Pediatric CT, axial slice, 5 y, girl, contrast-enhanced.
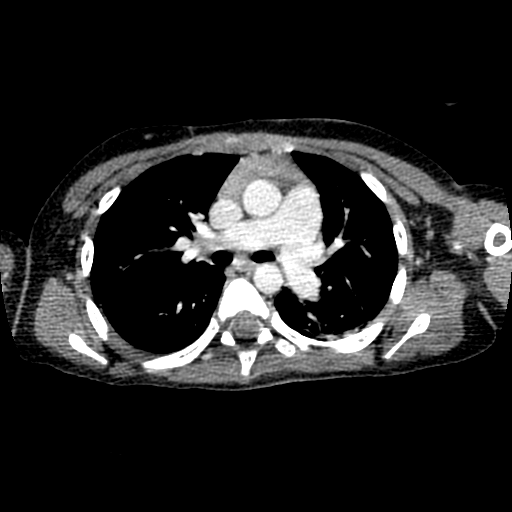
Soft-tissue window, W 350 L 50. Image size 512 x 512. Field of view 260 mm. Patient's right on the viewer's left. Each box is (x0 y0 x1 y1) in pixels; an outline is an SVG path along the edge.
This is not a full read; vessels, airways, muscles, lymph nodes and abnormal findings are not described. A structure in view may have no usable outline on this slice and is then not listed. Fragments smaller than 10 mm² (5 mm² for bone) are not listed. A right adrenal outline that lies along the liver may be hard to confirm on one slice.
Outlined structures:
| Label | Position |
|---|---|
| Right lung | outline M205 154L236 158L207 209L193 211L187 208L185 214L191 225L187 232L170 223L167 226L170 232H180L170 245L148 247L136 253L125 265L117 266L124 272L146 254L177 252L180 255L175 263L186 266L191 262H204L219 268L223 275L219 294L203 330L175 349L153 351L124 337L106 314L104 303L94 295V240L104 214L137 178L151 168L176 158Z with a hole M179 299L184 301V307L175 316L173 311Z; (213 252 230 263) |
| Thymus | outline M261 154H276L288 159L313 185L309 186L277 176L262 175L253 177L247 181L236 196L221 197L218 195L229 176L242 161L251 156Z |
| Spinal canal | (233 315 259 339) |
| Esophagus | (237 261 249 270) |
| Left lung | (276 291 307 327); outline M297 152L327 158L353 173L381 202L391 224L397 262L385 302L374 315L339 330L329 328L317 312L305 308L310 304L316 305L324 295V271L319 268L353 240L344 235L350 208H342L341 226L326 242L320 191L294 158Z with a hole M364 238V244L372 254L371 260L357 246Z |
| Bones | outline M72 333L79 336L90 349L102 357L106 362L103 363L90 355L75 349L68 340L70 334Z; (81 237 93 275); outline M88 300H90L94 304L104 319L106 324V337L104 339L99 337L89 318L87 311Z; (97 188 119 213); outline M212 318L217 323V331L192 360L179 366L157 369L153 368L152 371L148 370V368L145 365L146 362H150L158 358L181 351L195 342L206 331Z; outline M240 278L244 279L255 288L269 310V314L265 318L246 309L240 310L233 315L227 316L223 320L218 315L219 307L225 289L230 282Z; (221 332 234 345); (240 352 255 375); (258 328 271 343); outline M274 312H276L279 318L291 329L307 338L321 342L340 340L348 334L358 333L377 322L381 324V328L376 336L366 346L356 352H342L338 347L311 343L307 344L306 348L303 350L297 344L280 333L272 325L271 319Z; (277 340 295 356); (362 174 386 200); outline M423 313L429 316V323L427 327L422 332L414 334L407 338L389 357H385L386 354L407 333L414 320L420 314Z; (390 269 406 303); (393 221 407 254); (484 223 510 256) |
| Skin surface | outline M254 118H337L365 124L406 142L463 182L485 184L496 189L510 207L511 282L510 304L491 344L462 361L400 375L308 380L243 391L113 385L71 375L26 358L18 348L1 302V233H19L28 229L66 173L95 146L115 134L156 124H221Z |